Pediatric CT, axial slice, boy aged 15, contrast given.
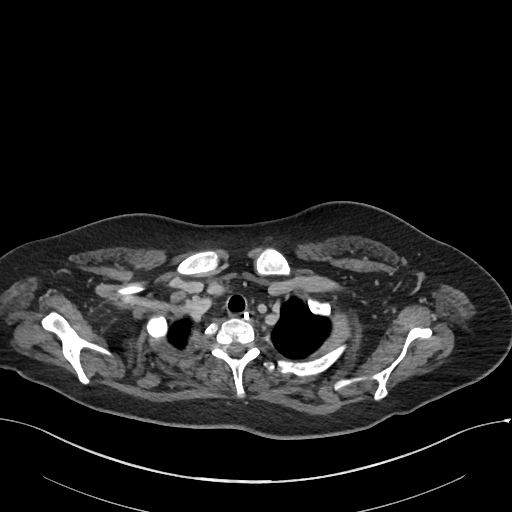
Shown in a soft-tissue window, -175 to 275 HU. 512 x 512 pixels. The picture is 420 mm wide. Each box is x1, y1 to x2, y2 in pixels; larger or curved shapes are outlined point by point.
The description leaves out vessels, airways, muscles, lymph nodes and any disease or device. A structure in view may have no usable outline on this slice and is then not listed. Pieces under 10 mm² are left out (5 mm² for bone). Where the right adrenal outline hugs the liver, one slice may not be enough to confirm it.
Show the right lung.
Outline [184, 320, 187, 321, 188, 330, 185, 336, 185, 343, 183, 346, 179, 347, 170, 340, 168, 333, 175, 323]; area 2.7 cm².
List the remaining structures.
- Vertebral canal: outline [232, 343, 238, 343, 242, 345, 244, 350, 242, 356, 230, 356, 228, 354, 228, 347]
- Esophagus: outline [247, 310, 252, 310, 256, 315, 256, 320, 252, 325, 249, 322, 239, 318, 239, 314]; area 1.3 cm²
- Left lung: outline [291, 298, 300, 300, 312, 314, 324, 317, 329, 322, 329, 331, 325, 338, 317, 348, 303, 357, 287, 357, 276, 348, 272, 341, 272, 331, 280, 319, 280, 310, 283, 304]; area 16.0 cm²
- Bone: outline [53, 312, 60, 315, 80, 338, 91, 344, 99, 346, 108, 352, 105, 353, 87, 346, 84, 346, 80, 349, 79, 362, 88, 380, 86, 383, 80, 380, 77, 372, 64, 356, 62, 351, 62, 341, 59, 336, 55, 332, 47, 330, 42, 325, 42, 320]; outline [161, 316, 165, 319, 166, 330, 163, 335, 154, 337, 148, 332, 147, 326, 151, 319, 158, 318]; outline [201, 252, 213, 252, 216, 255, 216, 265, 213, 269, 206, 272, 192, 274, 184, 274, 178, 271, 179, 265, 185, 259]; x1=205 y1=324 x2=216 y2=333; outline [254, 347, 259, 351, 259, 353, 253, 359, 251, 359, 242, 370, 241, 384, 243, 392, 239, 394, 236, 389, 233, 372, 229, 364, 222, 358, 215, 356, 212, 353, 212, 351, 218, 348, 231, 359, 240, 360, 250, 349]; outline [232, 319, 241, 320, 248, 323, 251, 326, 253, 330, 253, 339, 251, 341, 242, 343, 238, 340, 238, 336, 233, 334, 231, 336, 231, 341, 228, 344, 220, 343, 216, 339, 216, 336, 222, 328, 222, 325, 225, 322]; outline [267, 250, 275, 250, 283, 256, 289, 268, 288, 273, 264, 274, 258, 271, 258, 258, 262, 253]; outline [340, 347, 343, 347, 343, 349, 334, 361, 325, 369, 316, 373, 298, 375, 292, 371, 283, 372, 282, 367, 279, 364, 279, 362, 282, 361, 290, 362, 294, 365, 312, 362]; outline [309, 300, 320, 304, 328, 304, 330, 308, 329, 313, 323, 314, 313, 312, 308, 305]; x1=335 y1=378 x2=364 y2=388; outline [415, 327, 430, 329, 430, 336, 427, 338, 416, 337, 409, 343, 404, 356, 394, 366, 387, 377, 385, 382, 385, 389, 387, 392, 386, 394, 376, 399, 374, 396, 379, 386, 379, 382, 374, 376, 388, 368, 398, 358, 402, 352, 410, 330]
- Body surface (skin): outline [336, 200, 360, 202, 384, 210, 456, 248, 486, 270, 510, 297, 510, 353, 474, 383, 408, 413, 394, 415, 353, 433, 313, 439, 273, 439, 232, 428, 172, 427, 113, 415, 85, 407, 0, 366, 2, 254, 35, 240, 123, 214, 157, 214, 198, 225, 248, 225, 283, 218]